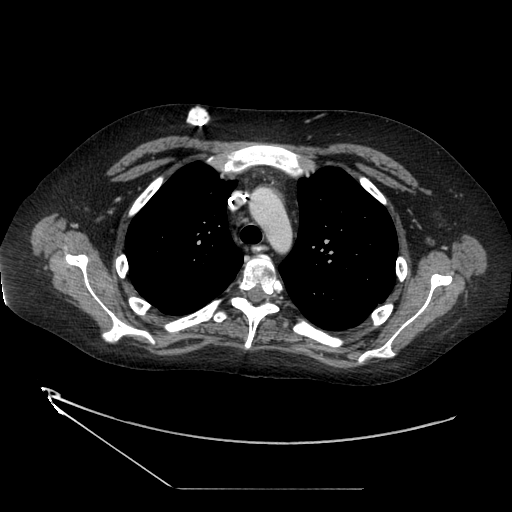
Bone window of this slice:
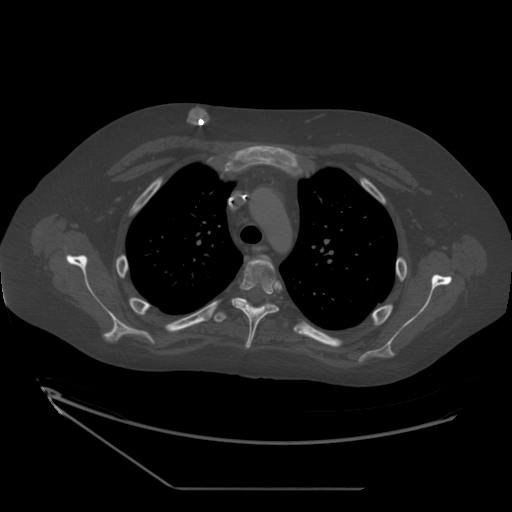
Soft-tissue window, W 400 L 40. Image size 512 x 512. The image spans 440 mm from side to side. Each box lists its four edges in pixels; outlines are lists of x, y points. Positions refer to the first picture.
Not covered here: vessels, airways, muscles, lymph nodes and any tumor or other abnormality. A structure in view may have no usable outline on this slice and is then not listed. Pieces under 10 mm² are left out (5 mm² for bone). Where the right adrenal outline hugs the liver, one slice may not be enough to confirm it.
Pediatric CT, axial slice, male, 16 years old, with intravenous and oral contrast.
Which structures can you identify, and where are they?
[{"structure": "right lung", "location": ["outline (193, 162) (208, 166) (224, 182) (234, 183) (225, 213) (229, 234) (243, 256) (243, 262) (228, 285) (204, 305) (188, 313) (172, 315) (153, 305) (134, 286) (126, 255) (126, 234) (148, 201) (177, 171)"]},
{"structure": "spinal canal", "location": ["left=249, top=287, right=264, bottom=304"]},
{"structure": "esophagus", "location": ["left=251, top=245, right=267, bottom=252"]},
{"structure": "left lung", "location": ["outline (328, 166) (340, 168) (348, 174) (387, 211) (397, 237) (391, 290) (361, 322) (344, 329) (325, 329) (312, 322) (292, 300) (278, 269) (298, 237) (298, 182)"]},
{"structure": "bones", "location": ["outline (67, 253) (72, 255) (84, 254) (87, 256) (88, 262) (86, 265) (86, 273) (88, 283) (94, 294) (120, 321) (133, 328) (147, 332) (152, 337) (154, 343) (152, 343) (144, 336) (135, 334) (124, 334) (114, 341) (106, 340) (103, 334) (112, 328) (112, 319) (86, 287) (84, 282) (84, 275) (81, 269) (78, 266) (70, 266) (65, 261) (65, 255)", "left=115, top=255, right=127, bottom=277", "left=129, top=297, right=149, bottom=315", "outline (158, 178) (161, 178) (162, 180) (159, 187) (137, 211) (130, 214) (130, 210) (134, 202) (148, 186)", "outline (215, 300) (219, 301) (213, 313) (216, 314) (218, 312) (222, 312) (225, 315) (225, 318) (220, 322) (214, 320) (213, 314) (205, 321) (178, 330) (176, 332) (170, 332) (166, 328) (166, 325) (170, 322) (193, 314)", "left=223, top=145, right=302, bottom=175", "outline (236, 297) (245, 298) (254, 307) (258, 307) (266, 303) (274, 304) (278, 307) (278, 310) (276, 312) (266, 314) (259, 321) (256, 326) (251, 344) (248, 348) (245, 346) (245, 343) (249, 332) (249, 323) (246, 315) (240, 309) (232, 304) (232, 298)", "outline (261, 255) (262, 257) (265, 256) (269, 258) (275, 270) (277, 280) (276, 283) (281, 289) (274, 289) (270, 294) (267, 294) (259, 285) (256, 285) (249, 291) (240, 291) (238, 286) (239, 285) (236, 282) (242, 278) (242, 271) (246, 267) (246, 264) (252, 259) (258, 260)", "outline (302, 322) (307, 323) (317, 330) (333, 338) (337, 338) (340, 341) (339, 345) (336, 347) (332, 347) (310, 337) (295, 332) (293, 328) (297, 324)", "outline (435, 273) (441, 275) (450, 275) (452, 277) (452, 280) (447, 285) (437, 286) (432, 292) (429, 303) (425, 309) (405, 326) (392, 340) (390, 348) (394, 354) (391, 357) (379, 357) (375, 355) (369, 355) (360, 362) (358, 359) (362, 354) (369, 350) (374, 350) (383, 346) (401, 327) (402, 324) (417, 313) (428, 296) (430, 289) (430, 278)", "outline (361, 178) (367, 179) (382, 194) (385, 198) (385, 203) (381, 202) (363, 187) (360, 183)", "left=371, top=304, right=392, bottom=325", "left=396, top=257, right=407, bottom=280"]},
{"structure": "skin surface", "location": ["outline (181, 103) (257, 110) (352, 110) (396, 120) (427, 135) (442, 146) (488, 194) (510, 231) (510, 290) (503, 312) (426, 367) (396, 381) (378, 385) (247, 377) (190, 369) (131, 369) (96, 359) (13, 312) (1, 293) (0, 242) (22, 201) (75, 148) (106, 125) (138, 110)"]}]